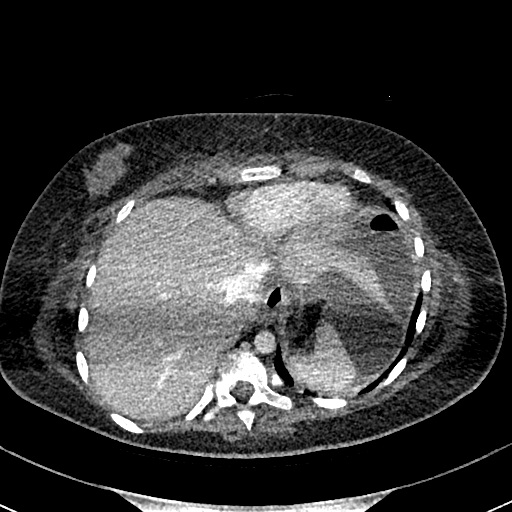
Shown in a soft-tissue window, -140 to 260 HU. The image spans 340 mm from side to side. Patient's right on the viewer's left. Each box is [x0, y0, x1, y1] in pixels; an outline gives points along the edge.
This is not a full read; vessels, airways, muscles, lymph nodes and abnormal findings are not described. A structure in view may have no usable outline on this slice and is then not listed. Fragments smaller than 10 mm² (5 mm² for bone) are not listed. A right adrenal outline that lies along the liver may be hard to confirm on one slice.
CT, axial slice, 13 y, male, contrast given.
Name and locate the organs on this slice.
[{"structure": "liver", "location": ["outline 180,196 192,197 220,209 264,242 294,244 322,240 362,254 370,261 385,299 402,322 338,271 324,271 305,282 290,284 280,277 277,265 269,257 255,258 214,286 216,294 225,294 227,306 239,299 248,300 256,304 257,313 252,325 245,328 231,345 218,352 209,378 194,402 182,413 158,420 139,419 118,411 94,384 86,354 85,336 91,320 90,291 97,276 100,250 117,227 137,209 154,200"]},
{"structure": "heart", "location": ["outline 285,182 341,184 349,191 352,205 330,230 310,239 293,242 269,241 256,235 227,207 228,200 239,192"]},
{"structure": "spinal canal", "location": ["[233, 384, 251, 398]"]},
{"structure": "esophagus", "location": ["outline 279,282 283,283 288,289 288,296 285,304 278,318 275,321 262,321 260,319 260,313 264,296 273,285"]},
{"structure": "left lung", "location": ["outline 278,354 281,357 281,361 290,376 291,380 289,382 283,379 276,370 274,362", "[408, 307, 417, 335]"]},
{"structure": "spleen", "location": ["outline 324,323 332,328 353,365 355,373 353,383 347,390 342,392 326,393 311,389 300,381 289,362 289,358 293,355 310,356 314,352 316,328"]},
{"structure": "bones", "location": ["outline 79,352 83,355 87,365 88,373 86,382 82,378 76,362 76,356", "[78, 308, 88, 330]", "[86, 265, 96, 286]", "outline 112,414 117,414 128,419 133,422 141,431 133,432 125,429 113,419 111,415", "[116, 200, 133, 222]", "outline 210,384 213,385 211,388 212,396 210,400 194,417 189,420 186,419 186,416 201,399 204,394 206,386", "[204, 411, 213, 419]", "outline 243,352 250,353 265,369 266,385 276,394 289,399 291,406 288,409 277,407 264,401 251,404 249,400 255,391 255,388 249,381 244,381 242,379 238,379 229,390 229,394 234,398 235,402 227,406 220,407 218,405 215,385 222,379 222,373 228,373", "[238, 410, 253, 429]", "outline 266,166 270,167 263,179 242,179 241,173 245,169 258,167 263,168", "[272, 374, 281, 384]", "outline 335,397 344,400 346,403 338,408 326,408 320,406 314,401 315,398 331,399", "[354, 170, 370, 182]", "[383, 358, 405, 384]", "[395, 201, 408, 219]", "[414, 237, 423, 256]", "[416, 310, 425, 332]", "[421, 270, 430, 291]"]},
{"structure": "skin surface", "location": ["outline 200,112 301,112 343,116 391,130 431,156 453,179 481,221 503,278 507,320 497,356 482,381 439,413 374,441 289,457 238,461 162,453 119,443 29,403 2,380 1,271 22,222 42,191 77,152 101,136 154,118"]}]